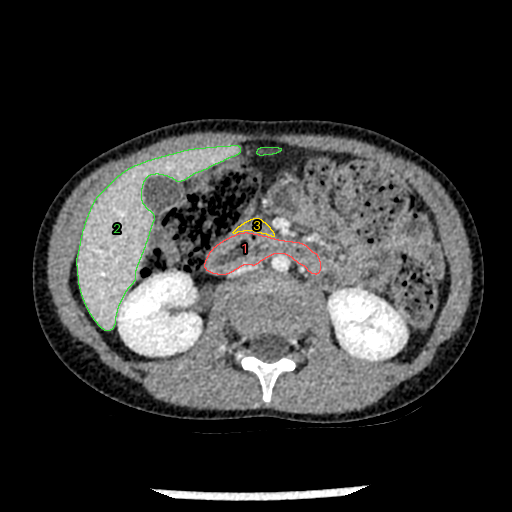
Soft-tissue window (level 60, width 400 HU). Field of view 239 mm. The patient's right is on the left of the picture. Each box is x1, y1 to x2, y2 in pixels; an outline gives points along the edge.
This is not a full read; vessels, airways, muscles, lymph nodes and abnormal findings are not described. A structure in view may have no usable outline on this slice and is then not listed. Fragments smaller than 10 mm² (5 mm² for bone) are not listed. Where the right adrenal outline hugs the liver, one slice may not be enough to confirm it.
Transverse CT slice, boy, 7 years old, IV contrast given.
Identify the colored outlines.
1: duodenum
2: liver
3: pancreas
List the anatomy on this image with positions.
Liver: outline [230, 145, 238, 145, 240, 152, 184, 180, 176, 181, 157, 173, 145, 179, 141, 199, 153, 213, 154, 220, 135, 271, 135, 280, 118, 306, 115, 324, 110, 330, 101, 328, 82, 298, 76, 265, 82, 230, 96, 197, 118, 175, 134, 165, 183, 150]; x1=256 y1=147 x2=281 y2=155
Gallbladder: x1=143 y1=175 x2=181 y2=212
Pancreas: x1=232 y1=218 x2=274 y2=236
Duodenum: outline [244, 232, 306, 245, 319, 258, 319, 272, 311, 273, 303, 265, 284, 253, 274, 253, 254, 265, 244, 264, 226, 274, 217, 274, 206, 270, 204, 263, 213, 247, 231, 236]
Small bowel: outline [277, 182, 299, 184, 312, 203, 341, 216, 357, 241, 367, 248, 384, 243, 410, 216, 418, 212, 424, 214, 441, 247, 443, 278, 438, 279, 424, 259, 403, 251, 393, 262, 385, 294, 359, 285, 324, 290, 310, 277, 322, 271, 320, 255, 343, 264, 347, 260, 346, 249, 335, 239, 283, 215, 272, 214, 268, 210, 269, 191]
Large bowel: outline [239, 156, 250, 160, 261, 173, 260, 193, 254, 212, 208, 250, 197, 275, 172, 269, 137, 283, 138, 270, 157, 214, 180, 200, 183, 182]; outline [315, 156, 326, 156, 336, 164, 371, 158, 390, 166, 413, 193, 415, 210, 404, 217, 380, 243, 372, 246, 363, 244, 337, 210, 317, 205, 306, 193, 303, 186, 305, 167, 307, 161]; outline [402, 253, 408, 253, 422, 260, 430, 269, 435, 280, 438, 294, 437, 308, 432, 320, 423, 328, 409, 323, 400, 313, 393, 298, 391, 275, 396, 261]
Right kidney: outline [175, 271, 187, 274, 198, 294, 191, 305, 172, 307, 170, 312, 173, 315, 183, 311, 197, 313, 202, 320, 202, 330, 191, 346, 174, 355, 152, 357, 136, 353, 125, 344, 118, 331, 117, 318, 122, 304, 144, 281]
Left kidney: outline [345, 287, 366, 290, 382, 298, 395, 309, 409, 331, 406, 342, 396, 354, 387, 359, 370, 361, 350, 355, 339, 344, 327, 299, 331, 293]
Bone: outline [248, 356, 253, 356, 265, 363, 274, 363, 282, 358, 287, 358, 295, 364, 295, 367, 292, 370, 282, 371, 277, 376, 271, 388, 271, 397, 268, 402, 264, 401, 262, 398, 264, 393, 258, 376, 253, 371, 244, 369, 242, 367, 241, 360, 244, 357]
Body surface (skin): outline [209, 118, 325, 120, 359, 126, 415, 151, 453, 184, 469, 210, 479, 238, 483, 293, 477, 323, 465, 349, 444, 377, 423, 396, 390, 413, 342, 423, 308, 423, 267, 417, 179, 419, 147, 413, 107, 397, 80, 379, 58, 357, 40, 325, 32, 282, 36, 240, 53, 200, 78, 170, 107, 150, 162, 126]